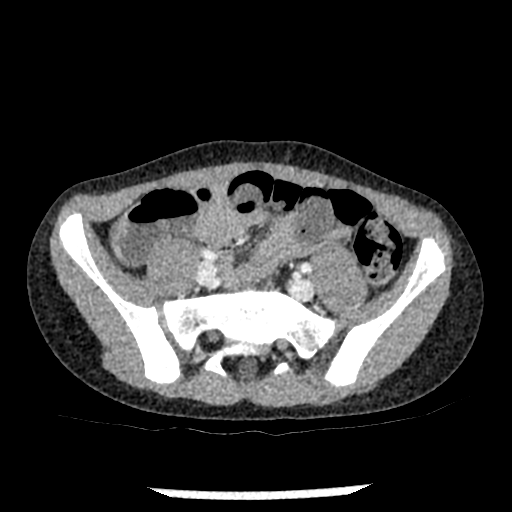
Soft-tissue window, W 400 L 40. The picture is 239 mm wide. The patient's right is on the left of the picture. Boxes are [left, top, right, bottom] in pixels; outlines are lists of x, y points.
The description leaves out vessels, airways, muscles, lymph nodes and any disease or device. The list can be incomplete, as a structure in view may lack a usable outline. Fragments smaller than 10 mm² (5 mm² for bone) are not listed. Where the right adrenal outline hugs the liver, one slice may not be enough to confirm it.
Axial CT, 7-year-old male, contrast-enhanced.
On this slice:
[{"structure": "small intestine", "location": ["outline 217,177 227,177 225,200 229,208 240,216 250,215 259,207 284,216 296,212 293,235 300,243 307,245 324,240 334,232 338,223 350,229 349,239 344,245 328,242 305,257 285,261 242,290 231,290 223,282 215,265 220,258 217,251 182,235 158,237 152,243 146,261 139,266 126,267 120,262 112,244 118,236 122,216 144,194 167,184 193,183 with a hole 261,222 272,225 271,234 253,258 236,269 235,251 220,248 251,225"], "area": "23.8 cm²"},
{"structure": "large intestine", "location": ["[109, 220, 120, 240]", "outline 251,169 264,170 276,178 307,186 349,188 364,196 401,236 402,258 397,274 380,286 373,285 366,278 351,250 353,229 349,225 337,222 326,236 304,243 295,233 299,220 296,210 284,214 257,206 250,213 236,211 227,200 228,184 237,174"], "area": "18.9 cm²"},
{"structure": "bones", "location": ["outline 75,213 81,215 88,249 106,283 123,300 136,306 155,308 158,314 157,322 178,360 179,375 172,382 158,383 145,376 141,352 126,321 104,291 64,248 59,230 66,219", "outline 249,290 276,291 292,297 312,313 331,320 334,323 333,333 321,347 316,347 310,357 302,357 287,339 276,338 270,343 253,343 255,352 224,354 219,364 225,375 206,369 206,363 212,356 240,341 227,337 218,328 210,328 201,330 191,348 184,349 167,326 163,305 178,299", "[274, 363, 288, 373]", "outline 425,238 431,238 443,254 444,270 418,293 379,335 363,359 355,381 336,386 325,376 347,334 355,326 380,316 397,301 413,273 422,241"]},
{"structure": "skin surface", "location": ["outline 221,140 281,140 311,144 428,196 450,214 477,262 483,305 479,327 468,353 443,383 410,403 366,415 317,420 203,421 151,413 117,402 86,385 58,360 34,319 26,279 30,246 49,208 66,190 86,180 120,172 183,148"]}]